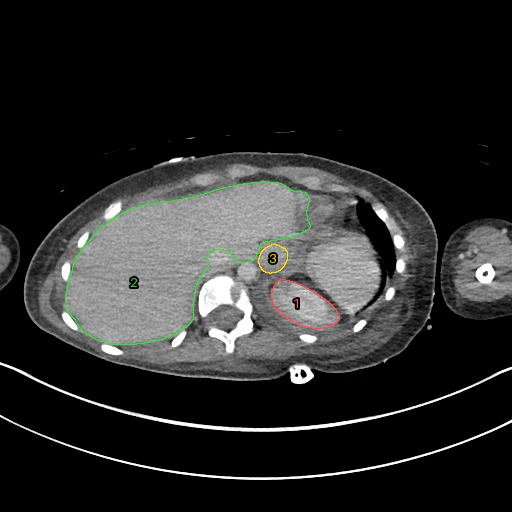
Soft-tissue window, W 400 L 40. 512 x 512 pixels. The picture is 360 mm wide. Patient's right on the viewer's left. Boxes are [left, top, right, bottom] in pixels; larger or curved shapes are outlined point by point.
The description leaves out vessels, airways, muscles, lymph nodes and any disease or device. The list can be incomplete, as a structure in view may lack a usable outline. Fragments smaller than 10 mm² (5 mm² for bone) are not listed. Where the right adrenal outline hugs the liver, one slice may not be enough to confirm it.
Axial CT, 16-year-old girl, contrast given.
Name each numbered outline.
1: left kidney
2: liver
3: esophagus
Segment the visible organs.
Liver: outline 251,182 278,182 291,190 305,192 309,197 306,211 309,229 292,237 261,243 251,261 238,262 222,249 212,251 207,257 208,267 195,287 193,319 169,337 136,344 112,344 95,339 80,329 66,309 65,295 76,258 99,229 117,215 138,206 188,198; about 111.6 cm² on this slice
Spinal canal: [208, 306, 242, 328]
Esophagus: [258, 244, 287, 273]; about 3.4 cm² on this slice
Left kidney: [271, 279, 339, 328]; about 11.1 cm² on this slice
Spleen: outline 343,237 358,237 369,242 380,271 379,285 375,294 354,313 347,312 331,299 314,282 306,268 307,257 315,247; about 20.5 cm² on this slice
Heart: [308, 203, 334, 224]; about 2.2 cm² on this slice
Left lung: outline 360,205 368,205 375,215 385,225 389,233 391,245 393,247 394,260 394,263 391,268 382,256 382,252 376,246 366,231 366,228 362,224 358,216 358,207; about 4.9 cm² on this slice
Skeleton: [61, 263, 70, 279]; [62, 313, 76, 329]; [78, 233, 87, 247]; [101, 344, 121, 354]; [105, 203, 120, 218]; [172, 331, 185, 346]; [199, 276, 233, 316]; outline 242,291 244,291 247,300 251,306 249,317 252,322 252,326 251,330 248,333 242,334 234,339 233,348 229,352 226,349 226,344 220,339 211,336 209,334 209,331 212,328 215,328 228,334 237,327 238,322 244,317 244,312 236,305; [300, 334, 315, 342]; [354, 320, 365, 331]; [376, 209, 386, 220]; [386, 288, 393, 299]; [394, 235, 403, 248]; [397, 260, 403, 271]; [475, 263, 494, 283]
Outer skin contour: outline 224,152 291,152 327,158 388,180 422,206 439,243 434,267 434,295 427,323 404,349 381,363 345,373 320,372 300,361 291,367 286,377 271,379 238,381 177,377 119,365 61,341 41,329 31,318 19,274 1,287 18,266 14,241 1,226 13,234 25,261 60,220 105,186 171,158; outline 484,218 511,223 511,314 493,319 471,319 456,313 445,302 441,266 451,235 463,225